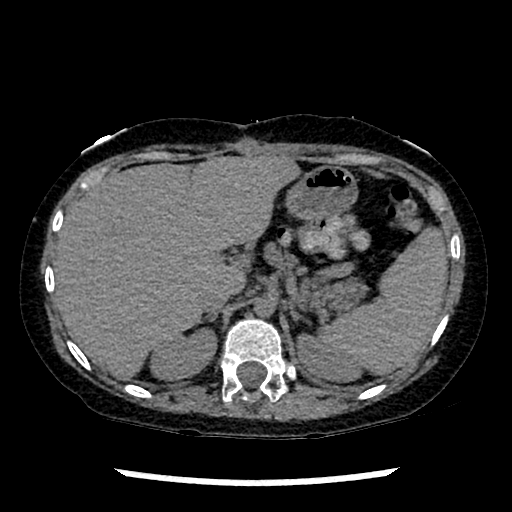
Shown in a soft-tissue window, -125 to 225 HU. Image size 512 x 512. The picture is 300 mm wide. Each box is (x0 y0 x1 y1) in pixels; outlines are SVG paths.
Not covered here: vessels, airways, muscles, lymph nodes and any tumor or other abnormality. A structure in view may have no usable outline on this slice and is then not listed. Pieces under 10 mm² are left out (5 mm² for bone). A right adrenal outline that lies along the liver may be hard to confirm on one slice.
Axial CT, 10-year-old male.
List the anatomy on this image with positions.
Spinal canal: (236 361 267 387). Liver at outline M272 155L291 159L300 174L277 190L269 221L255 244L242 289L237 293H211L193 324L157 342L133 375H118L94 360L65 322L55 290L58 237L79 199L107 178L131 168L156 164L190 165L216 157Z. Spleen: outline M429 226H434L441 233L448 266L439 310L425 341L405 363L382 375L372 373L325 341L318 329L373 302L379 295L381 275L417 234Z. Stomach at outline M323 166L346 169L357 183V199L343 211L324 217L304 218L294 215L286 205L288 190L305 175Z. Pancreas at outline M267 242H274L281 249L295 256L314 278L332 282L349 276L361 277L369 286L366 300L325 323L319 321L314 313L302 310L295 302L296 282L265 261L263 247Z. Small intestine: outline M354 259L358 260V264L350 273L342 277L327 279L319 277L313 273L317 269Z. Large intestine: outline M345 213L353 214L357 221L369 232L370 242L363 251L353 249L343 259L334 260L322 252L308 255L301 251L294 240L287 247H283L276 239L275 231L279 226L293 228L308 220Z; (384 183 422 233). Right adrenal gland: (196 312 217 323). The left adrenal gland is at (289 302 311 326). Right kidney at outline M207 327L211 328L216 335L217 348L202 369L194 375L176 381L159 380L151 374L149 367L150 355L157 344L173 336L186 335Z. Left kidney at outline M304 331L312 333L356 362L362 370L361 375L352 381L332 382L320 379L308 372L298 359L295 343L296 336Z. The bones are at (45 268 54 290); (52 212 62 230); (68 342 89 368); (126 385 149 397); outline M247 320H256L269 325L279 337L280 356L284 364L281 377L287 389L272 403H269L270 397L260 388L266 378L267 368L255 359L244 360L236 367V376L241 387L230 396V399L226 401L221 395L224 383L222 360L226 352L228 335L240 322Z; (288 367 294 377); (360 386 384 398); (432 318 446 343); (450 237 459 257). The skin surface is at outline M291 114L344 116L367 122L419 146L457 182L479 224L487 260L485 312L467 358L446 386L418 411L397 421L335 435L295 439L212 437L151 429L98 415L47 368L30 341L22 320L19 295L22 253L30 224L44 196L90 145L136 124L165 118H203L243 124Z.